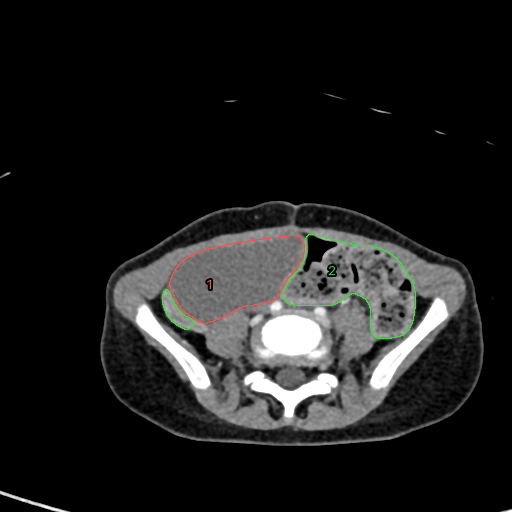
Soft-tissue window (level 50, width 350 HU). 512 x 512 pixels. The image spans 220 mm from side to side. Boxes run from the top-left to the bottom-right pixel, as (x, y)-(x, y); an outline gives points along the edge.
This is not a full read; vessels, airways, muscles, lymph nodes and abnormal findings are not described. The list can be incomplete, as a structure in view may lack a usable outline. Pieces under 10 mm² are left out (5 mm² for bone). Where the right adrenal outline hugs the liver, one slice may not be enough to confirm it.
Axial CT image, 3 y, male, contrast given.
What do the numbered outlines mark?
1: urinary bladder
2: large intestine
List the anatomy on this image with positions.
Large intestine: outline (165, 289) (169, 291) (178, 309) (183, 314) (194, 321) (193, 325) (190, 328) (184, 329) (176, 325) (171, 321) (166, 314) (162, 304) (162, 294); outline (308, 234) (376, 246) (392, 254) (414, 286) (415, 308) (409, 329) (396, 337) (375, 337) (370, 329) (369, 305) (354, 293) (332, 305) (287, 303) (282, 291) (304, 259). The urinary bladder is at outline (288, 235) (301, 237) (303, 257) (274, 300) (240, 307) (206, 323) (185, 313) (176, 302) (169, 286) (170, 278) (178, 264) (191, 254) (235, 242). The skeleton is at outline (143, 305) (148, 308) (162, 329) (201, 364) (209, 380) (209, 384) (206, 387) (201, 388) (195, 386) (174, 355) (163, 344) (138, 324) (136, 317) (138, 310); outline (257, 371) (261, 372) (265, 379) (288, 391) (293, 391) (304, 384) (316, 380) (318, 376) (323, 373) (333, 376) (337, 382) (336, 385) (331, 386) (330, 390) (326, 393) (312, 394) (300, 400) (294, 406) (292, 415) (288, 417) (284, 414) (285, 407) (280, 400) (268, 392) (257, 391) (253, 389) (251, 382) (247, 384) (245, 382) (245, 379) (248, 375); (260, 315)-(324, 357); outline (437, 298) (445, 305) (447, 312) (446, 317) (430, 330) (409, 351) (399, 363) (386, 385) (378, 388) (374, 387) (370, 381) (379, 363) (419, 326). Outer skin contour at outline (274, 201) (327, 204) (360, 212) (453, 258) (465, 268) (477, 297) (483, 357) (476, 384) (458, 409) (436, 423) (392, 439) (318, 446) (272, 446) (181, 437) (144, 419) (120, 401) (106, 379) (100, 353) (105, 295) (113, 273) (130, 258) (204, 215) (225, 208).